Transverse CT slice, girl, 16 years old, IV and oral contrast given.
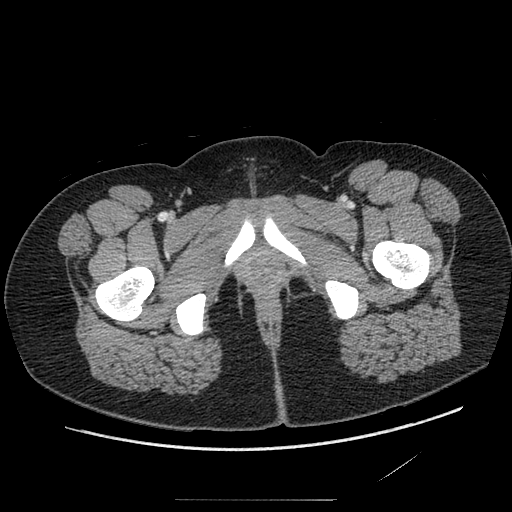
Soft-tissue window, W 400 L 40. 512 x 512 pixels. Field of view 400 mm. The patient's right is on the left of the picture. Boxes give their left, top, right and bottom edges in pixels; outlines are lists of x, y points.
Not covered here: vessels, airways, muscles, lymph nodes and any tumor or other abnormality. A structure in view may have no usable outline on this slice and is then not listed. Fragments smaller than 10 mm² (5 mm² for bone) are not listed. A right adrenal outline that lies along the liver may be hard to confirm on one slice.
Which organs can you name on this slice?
Upper right femur, rectum and upper left femur.
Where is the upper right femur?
Outline (135, 267) (144, 267) (151, 272) (154, 279) (153, 288) (142, 302) (141, 311) (136, 317) (130, 320) (115, 319) (100, 307) (96, 299) (96, 291) (101, 284); area 13.3 cm².
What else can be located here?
- Rectum: outline (265, 286) (274, 288) (277, 292) (276, 303) (271, 308) (264, 307) (258, 301) (257, 298) (258, 292) (261, 288); area 2.3 cm²
- Upper left femur: outline (386, 241) (415, 245) (427, 253) (428, 271) (419, 285) (412, 288) (399, 287) (395, 285) (390, 278) (384, 276) (375, 268) (372, 260) (374, 248) (378, 243); area 12.7 cm²
- Remaining bones: outline (201, 293) (205, 296) (202, 330) (198, 333) (191, 335) (182, 331) (177, 321) (176, 308) (187, 299); outline (246, 221) (251, 224) (253, 228) (254, 240) (247, 249) (244, 250) (236, 259) (228, 264) (225, 260) (227, 251) (235, 241) (244, 222); outline (268, 218) (272, 220) (280, 233) (298, 249) (304, 259) (304, 262) (301, 262) (289, 256) (281, 250) (269, 244) (264, 235) (264, 225); outline (329, 280) (345, 283) (356, 289) (358, 293) (358, 307) (352, 316) (342, 318) (339, 317) (336, 313) (335, 308) (325, 287) (326, 282)
- Body surface (skin): outline (244, 136) (280, 136) (317, 152) (350, 140) (412, 144) (435, 152) (470, 173) (495, 204) (511, 240) (509, 296) (497, 338) (484, 366) (440, 391) (371, 417) (321, 427) (272, 427) (245, 433) (176, 431) (132, 423) (73, 403) (37, 383) (28, 371) (14, 338) (4, 302) (4, 286) (16, 248) (38, 213) (60, 191) (87, 176) (136, 164) (173, 166) (208, 146)